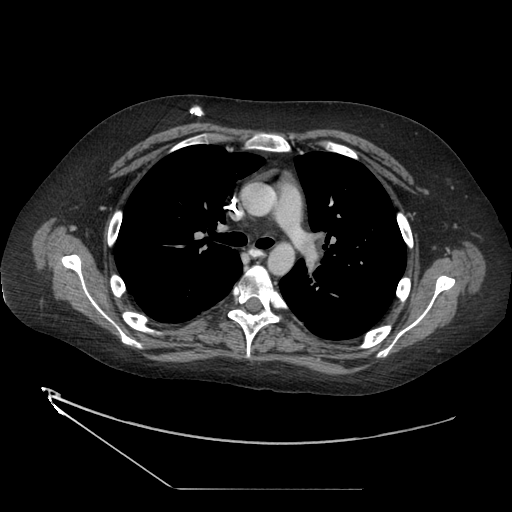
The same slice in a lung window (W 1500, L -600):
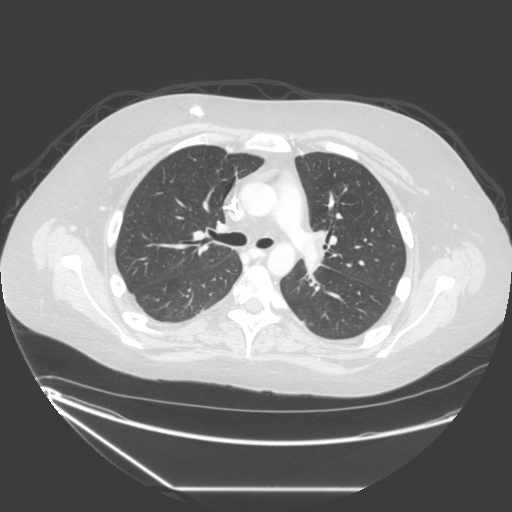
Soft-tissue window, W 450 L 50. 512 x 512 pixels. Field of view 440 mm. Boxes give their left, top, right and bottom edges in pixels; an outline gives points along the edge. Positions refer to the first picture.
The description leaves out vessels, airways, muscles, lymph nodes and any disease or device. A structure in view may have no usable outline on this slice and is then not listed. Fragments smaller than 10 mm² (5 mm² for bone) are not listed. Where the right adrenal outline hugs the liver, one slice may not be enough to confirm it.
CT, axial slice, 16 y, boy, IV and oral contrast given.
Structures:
Vertebral canal: left=245, top=297, right=260, bottom=313
Right lung: outline (198, 144) (220, 146) (228, 153) (254, 154) (264, 161) (260, 167) (235, 181) (221, 206) (225, 220) (218, 221) (215, 226) (218, 233) (240, 232) (245, 236) (243, 245) (230, 246) (239, 256) (241, 273) (224, 297) (191, 318) (176, 322) (159, 321) (147, 314) (127, 289) (116, 265) (114, 249) (124, 208) (139, 182) (169, 154) with a hole (198, 230) (206, 230) (208, 236) (195, 240) (193, 233) with a hole (163, 243) (183, 243) (186, 246) (171, 248) (163, 246) with a hole (204, 243) (208, 248) (199, 254) (197, 248)
Left lung: outline (309, 152) (330, 152) (362, 164) (389, 197) (405, 245) (405, 268) (387, 308) (368, 329) (346, 339) (327, 339) (313, 333) (289, 307) (280, 290) (280, 281) (299, 260) (305, 265) (309, 284) (316, 284) (314, 272) (322, 264) (325, 246) (328, 248) (336, 242) (334, 235) (328, 238) (327, 231) (314, 231) (310, 226) (306, 194) (294, 164) (297, 156) with a hole (330, 194) (334, 198) (334, 204) (329, 208) (327, 204) with a hole (329, 291) (336, 293) (339, 297) (331, 296)
Esophagus: left=248, top=248, right=264, bottom=257
Bone: outline (72, 254) (79, 256) (81, 260) (82, 276) (86, 289) (92, 299) (99, 308) (128, 337) (138, 342) (141, 345) (141, 347) (137, 347) (134, 344) (124, 343) (122, 341) (117, 328) (95, 308) (85, 294) (78, 274) (74, 270) (66, 268) (61, 263) (61, 258) (63, 256); left=107, top=212, right=121, bottom=245; left=110, top=275, right=125, bottom=297; outline (127, 311) (138, 313) (144, 316) (146, 318) (144, 325) (153, 331) (140, 331) (130, 326) (123, 318) (123, 314); outline (203, 133) (207, 134) (209, 138) (206, 143) (191, 143) (171, 150) (180, 142); outline (258, 266) (264, 270) (262, 273) (268, 278) (273, 290) (282, 299) (285, 307) (275, 307) (271, 301) (269, 303) (269, 310) (279, 319) (276, 322) (262, 326) (255, 333) (250, 344) (248, 356) (246, 354) (246, 335) (244, 330) (236, 321) (228, 316) (228, 313) (232, 310) (239, 309) (247, 314) (259, 315) (265, 310) (262, 302) (258, 299) (253, 301) (247, 299) (243, 303) (240, 303) (237, 299) (240, 295) (234, 293) (235, 287) (245, 284) (248, 271); left=244, top=134, right=289, bottom=151; outline (328, 142) (349, 148) (356, 154) (357, 157) (351, 157) (333, 151) (330, 148) (327, 148); outline (386, 325) (390, 327) (390, 330) (388, 334) (379, 343) (369, 348) (361, 347) (365, 341) (365, 336) (369, 331); outline (441, 275) (446, 275) (448, 277) (453, 278) (455, 280) (454, 284) (448, 290) (443, 290) (436, 296) (426, 314) (413, 327) (405, 331) (396, 340) (386, 355) (378, 356) (378, 353) (388, 347) (400, 331) (414, 322) (423, 313) (433, 297) (433, 293) (435, 290) (435, 282); left=396, top=278, right=410, bottom=301; outline (398, 214) (401, 214) (406, 219) (409, 225) (413, 240) (413, 245) (411, 247) (408, 245) (402, 236) (402, 232) (400, 230) (397, 220)
Body surface (skin): outline (179, 94) (241, 100) (355, 102) (405, 116) (431, 130) (467, 168) (510, 239) (510, 289) (500, 321) (468, 348) (407, 383) (378, 393) (348, 396) (284, 393) (212, 381) (143, 377) (110, 367) (23, 323) (2, 296) (0, 272) (1, 252) (23, 206) (70, 149) (97, 124) (133, 104)